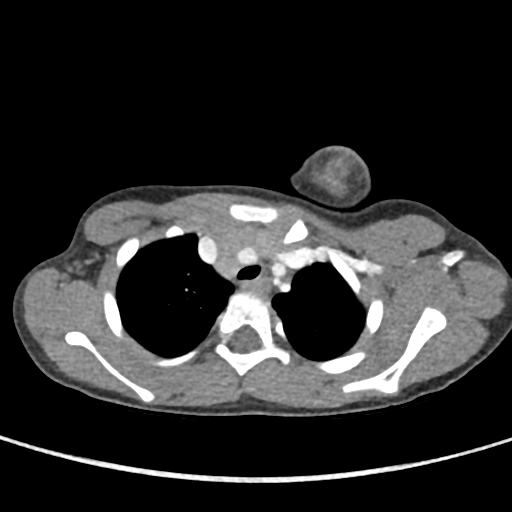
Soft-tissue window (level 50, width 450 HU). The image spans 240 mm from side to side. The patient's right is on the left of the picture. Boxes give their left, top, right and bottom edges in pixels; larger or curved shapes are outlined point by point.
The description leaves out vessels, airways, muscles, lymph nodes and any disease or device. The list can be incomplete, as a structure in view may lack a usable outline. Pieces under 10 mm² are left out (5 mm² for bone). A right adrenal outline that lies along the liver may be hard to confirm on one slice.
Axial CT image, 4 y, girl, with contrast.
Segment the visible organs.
| Structure | Location |
|---|---|
| Right lung | outline (188, 235) (197, 240) (195, 251) (198, 258) (230, 285) (232, 291) (196, 345) (178, 355) (161, 355) (142, 344) (124, 326) (118, 305) (118, 283) (124, 269) (141, 250) (155, 242); area 20.6 cm² |
| Vertebral canal | left=236, top=329, right=257, bottom=350 |
| Esophagus | left=241, top=277, right=270, bottom=292 |
| Left lung | outline (315, 264) (330, 266) (347, 285) (363, 311) (363, 324) (355, 340) (346, 349) (327, 359) (312, 359) (303, 355) (290, 342) (284, 322) (272, 304) (275, 296) (292, 290) (294, 277) (300, 271); area 13.1 cm² |
| Bone | outline (72, 331) (82, 333) (89, 340) (95, 350) (115, 370) (132, 383) (149, 391) (153, 395) (153, 398) (149, 401) (145, 401) (135, 390) (110, 372) (92, 351) (82, 345) (69, 344) (66, 341) (65, 336) (67, 333); outline (106, 293) (111, 294) (117, 306) (121, 326) (119, 336) (117, 336) (113, 332) (105, 316) (104, 297); left=116, top=239, right=138, bottom=265; left=158, top=352, right=194, bottom=365; left=166, top=226, right=182, bottom=236; outline (237, 294) (249, 294) (266, 305) (271, 342) (276, 348) (288, 354) (289, 360) (287, 363) (275, 356) (267, 357) (244, 373) (239, 374) (216, 351) (219, 344) (223, 344) (230, 352) (238, 354) (248, 354) (264, 348) (258, 332) (248, 323) (242, 324) (229, 333) (221, 331) (221, 317) (227, 311) (231, 298); outline (233, 205) (271, 208) (276, 211) (277, 215) (274, 219) (268, 222) (260, 220) (238, 219) (234, 217) (230, 212) (230, 208); left=284, top=220, right=307, bottom=243; outline (357, 352) (362, 352) (364, 354) (363, 358) (356, 365) (345, 371) (339, 373) (330, 373) (320, 367) (320, 365) (325, 362) (351, 355); outline (329, 254) (343, 260) (353, 270) (360, 285) (357, 292) (353, 289) (347, 280) (335, 267) (330, 259); outline (427, 307) (435, 309) (443, 315) (446, 322) (445, 326) (433, 334) (406, 365) (398, 378) (397, 389) (390, 393) (375, 388) (345, 392) (343, 390) (345, 385) (380, 374) (392, 366) (403, 355) (410, 336); left=367, top=300, right=382, bottom=332 |
| Body surface (skin) | outline (329, 146) (347, 148) (362, 159) (377, 196) (410, 200) (435, 210) (475, 238) (510, 269) (510, 337) (466, 374) (446, 387) (400, 407) (359, 416) (330, 419) (257, 415) (184, 417) (140, 413) (107, 405) (58, 383) (33, 361) (14, 321) (16, 291) (34, 267) (68, 243) (80, 219) (96, 201) (124, 188) (155, 184) (281, 188) (310, 155) |